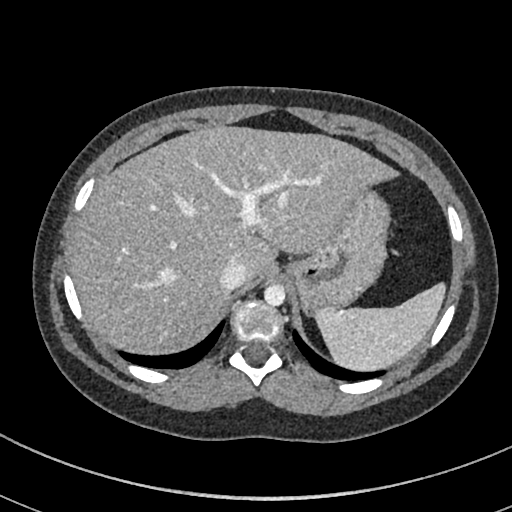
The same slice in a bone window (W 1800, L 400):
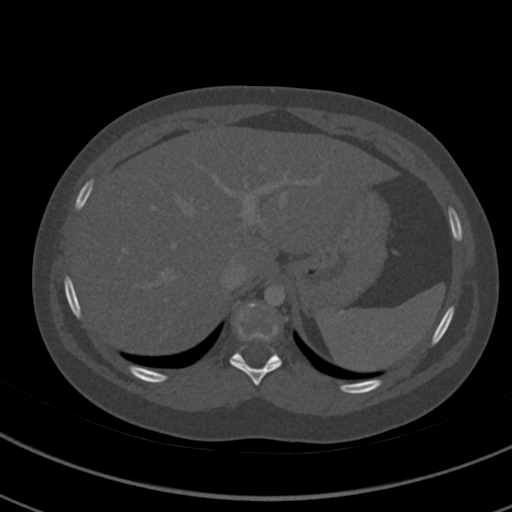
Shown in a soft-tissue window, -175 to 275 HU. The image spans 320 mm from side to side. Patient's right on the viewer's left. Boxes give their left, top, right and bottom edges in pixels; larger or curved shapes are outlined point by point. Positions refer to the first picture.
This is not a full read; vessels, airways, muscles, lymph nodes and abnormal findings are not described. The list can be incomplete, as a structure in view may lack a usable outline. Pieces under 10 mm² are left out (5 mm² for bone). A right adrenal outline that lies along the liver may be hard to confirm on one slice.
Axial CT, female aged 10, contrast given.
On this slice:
Liver: outline (219, 126) (329, 136) (366, 152) (399, 175) (363, 189) (347, 206) (326, 241) (314, 251) (305, 254) (278, 251) (264, 271) (226, 298) (215, 322) (190, 347) (167, 354) (140, 354) (114, 347) (102, 339) (91, 325) (76, 290) (71, 265) (72, 233) (76, 221) (101, 180) (126, 160) (172, 138). Right lung: outline (219, 325) (221, 325) (221, 328) (215, 342) (194, 363) (186, 365) (184, 367) (149, 367) (147, 365) (135, 363) (124, 356) (124, 354) (134, 354) (136, 356) (169, 356) (171, 354) (179, 354) (197, 346) (203, 340) (205, 340). The spinal canal is at outline (256, 340) (264, 342) (268, 348) (267, 359) (263, 363) (258, 365) (249, 363) (243, 356) (244, 346) (248, 342). Stomach at outline (369, 188) (382, 197) (391, 212) (383, 268) (378, 277) (351, 302) (341, 306) (319, 306) (308, 315) (300, 303) (288, 266) (323, 248) (336, 233) (353, 202). The left lung is at outline (296, 335) (308, 348) (311, 349) (326, 362) (334, 366) (338, 366) (344, 370) (348, 370) (350, 372) (374, 374) (360, 379) (341, 379) (339, 377) (333, 377) (327, 373) (323, 373) (319, 371) (300, 350) (295, 341). The spleen is at outline (442, 281) (446, 291) (439, 313) (426, 335) (405, 357) (372, 371) (350, 369) (334, 360) (315, 318) (318, 310) (396, 306). The bones are at outline (66, 276) (68, 276) (72, 281) (76, 293) (81, 314) (79, 318) (72, 311) (66, 297) (64, 288) (64, 280); outline (91, 179) (93, 180) (93, 184) (90, 194) (84, 205) (80, 209) (76, 209) (76, 198) (82, 187) (86, 182); outline (130, 366) (136, 366) (152, 370) (163, 374) (167, 377) (161, 382) (148, 382) (136, 377) (130, 371); outline (236, 352) (238, 352) (245, 362) (252, 368) (263, 367) (274, 353) (281, 360) (281, 364) (277, 368) (266, 373) (260, 380) (260, 382) (256, 385) (245, 372) (233, 366) (230, 363) (230, 358); left=238, top=325, right=277, bottom=339; outline (373, 379) (380, 380) (381, 383) (376, 388) (368, 392) (352, 394) (340, 389) (340, 386) (343, 384) (353, 384); outline (451, 306) (453, 306) (454, 309) (451, 320) (443, 335) (437, 342) (432, 344) (432, 336) (440, 320) (447, 309); outline (449, 207) (451, 207) (455, 211) (459, 218) (462, 229) (462, 237) (460, 240) (455, 239) (452, 234) (448, 216). The skin surface is at outline (216, 86) (326, 90) (376, 102) (423, 127) (447, 151) (463, 174) (485, 214) (493, 238) (498, 274) (497, 304) (489, 337) (474, 366) (461, 383) (428, 412) (380, 433) (332, 443) (262, 437) (206, 441) (162, 433) (121, 419) (84, 396) (58, 368) (40, 332) (32, 292) (36, 239) (58, 182) (87, 144) (120, 116) (164, 96).